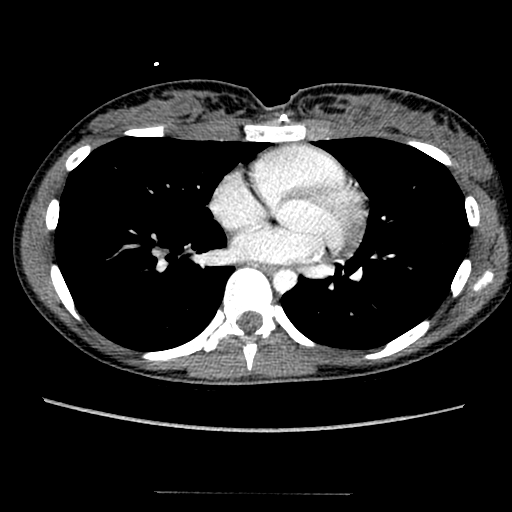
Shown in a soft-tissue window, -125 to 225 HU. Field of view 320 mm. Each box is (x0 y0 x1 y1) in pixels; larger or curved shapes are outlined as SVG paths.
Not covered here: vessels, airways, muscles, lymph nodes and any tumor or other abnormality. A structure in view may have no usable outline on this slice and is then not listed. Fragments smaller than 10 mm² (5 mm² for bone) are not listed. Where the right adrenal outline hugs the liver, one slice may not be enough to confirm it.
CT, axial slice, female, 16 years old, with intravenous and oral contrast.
Anatomy:
Spinal canal: (238 312 261 331)
Right lung: outline M128 137L265 143L262 149L246 161L237 162L223 175L203 206L219 225L225 244L199 252L188 241L175 254L176 262L183 257L203 270L228 266L232 271L225 280L221 300L206 325L190 339L164 349H134L101 333L78 308L56 254L60 201L70 173L95 150Z with a hole M127 227H132L139 235L127 232Z with a hole M151 231L158 235L162 246L174 252L168 257L171 264L162 274L153 270L135 274L137 269L155 264L149 253L153 244L149 237Z with a hole M136 241L144 246L124 250L108 262L103 260L121 243Z
Left lung: outline M351 138H376L410 146L442 164L463 197L468 229L465 252L439 304L412 327L374 347H337L315 341L291 321L282 304V297L301 278L326 280L338 274L340 278L346 276L352 282H358L364 275L362 265L349 274L345 269L364 240L373 202L358 178L319 145L325 140Z with a hole M383 213L396 220L392 224H384L379 219Z with a hole M375 249L381 253L394 251L397 255L386 262H367Z with a hole M332 280L336 286L331 292L326 288Z
Heart: outline M290 143L310 144L329 153L351 175L365 200L366 220L358 243L347 255L329 263L284 266L254 258L232 240L212 211V196L225 177L264 152Z
Esophagus: (258 265 277 274)
Right breast: outline M188 80L214 81L242 88L255 97L259 109L255 115L246 118L195 123H145L85 136L76 131V126L83 119L124 95L149 86Z
Left breast: outline M334 83L401 90L453 110L487 144L495 165V182L492 185L478 182L452 155L430 141L386 129L304 117L291 108L290 101L299 91Z
Bones: (45 200 58 229); outline M52 266H56L59 270L71 297L73 309L78 318L75 317L69 311L60 299L51 279Z; outline M84 146L89 147V152L76 166L69 170L66 167L67 159L77 149Z; (126 126 163 136); outline M243 269L254 270L265 277L271 291L270 305L279 306L292 325L311 341L312 345L297 342L274 316L272 321L275 326L267 336L257 334L256 331L263 323L262 316L254 310H246L235 320L243 334H227L212 349L207 351L202 347L190 354L166 360H150L144 357L151 352L176 348L198 336L211 323L219 310L224 311L228 281L236 272Z; (243 343 256 369); (245 125 305 141); outline M425 321L428 323L427 329L422 335L409 345L392 354L382 357H366L369 354L380 352L390 342Z; outline M411 141L426 143L436 147L448 157L450 163L446 164L439 161L410 144Z; outline M465 260H468L470 263V272L460 291L456 295H454L451 285L459 267Z; (465 196 479 225); (474 272 492 290)
Skin surface: outline M188 79L236 84L266 104L283 102L310 86L350 82L408 90L452 109L484 138L494 157L493 164L510 214V291L481 323L438 353L399 369L363 377L270 385H192L133 375L93 359L42 316L18 279L12 237L20 202L30 180L50 151L94 109L138 88Z